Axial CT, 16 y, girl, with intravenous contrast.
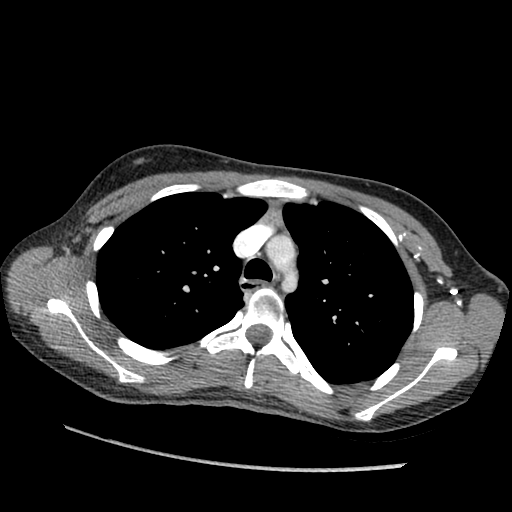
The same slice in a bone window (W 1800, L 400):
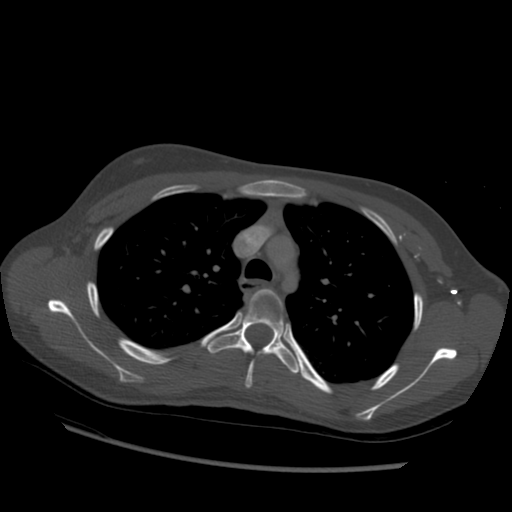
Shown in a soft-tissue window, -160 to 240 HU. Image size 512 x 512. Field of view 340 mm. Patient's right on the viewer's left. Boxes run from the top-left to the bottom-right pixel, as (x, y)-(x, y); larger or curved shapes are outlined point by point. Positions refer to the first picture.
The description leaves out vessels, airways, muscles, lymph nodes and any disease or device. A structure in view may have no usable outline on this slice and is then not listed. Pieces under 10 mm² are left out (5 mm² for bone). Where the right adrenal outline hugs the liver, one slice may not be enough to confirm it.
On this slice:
[{"structure": "right breast", "location": ["outline (164, 144) (189, 147) (224, 156) (230, 160) (230, 164) (226, 168) (157, 171) (134, 179) (91, 203) (84, 200) (83, 192) (114, 160) (139, 148)"]},
{"structure": "right lung", "location": ["outline (184, 192) (212, 192) (225, 199) (259, 199) (267, 207) (254, 223) (235, 236) (231, 244) (242, 262) (237, 283) (243, 294) (243, 305) (226, 323) (195, 341) (154, 349) (129, 338) (104, 313) (96, 285) (97, 258) (101, 248) (128, 218) (156, 200)"]},
{"structure": "esophagus", "location": ["outline (241, 280) (258, 281) (264, 283) (265, 285) (261, 288) (252, 291) (244, 291) (240, 287)"]},
{"structure": "vertebral canal", "location": ["outline (257, 323) (265, 324) (270, 328) (272, 332) (269, 341) (261, 346) (253, 345) (249, 342) (246, 337) (246, 332) (248, 328) (251, 325)"]},
{"structure": "thymus", "location": ["outline (271, 206) (280, 207) (281, 218) (285, 228) (276, 223) (258, 220) (267, 212)"]},
{"structure": "left lung", "location": ["outline (322, 202) (344, 206) (374, 224) (390, 242) (411, 285) (413, 320) (409, 333) (393, 362) (368, 379) (341, 383) (325, 379) (294, 336) (286, 309) (286, 297) (298, 289) (300, 282) (300, 248) (286, 226) (284, 208) (287, 204) (317, 206) with a hole (322, 277) (330, 281) (326, 286) (319, 280) with a hole (334, 313) (338, 316) (335, 325) (329, 318)"]},
{"structure": "bone", "location": ["outline (50, 299) (60, 299) (64, 301) (83, 333) (98, 349) (119, 366) (134, 374) (141, 376) (143, 379) (137, 384) (126, 385) (121, 382) (119, 378) (119, 373) (113, 364) (90, 346) (80, 333) (75, 323) (67, 315) (59, 312) (52, 313) (48, 309) (47, 302)", "outline (88, 282) (92, 282) (95, 285) (97, 291) (99, 313) (98, 317) (93, 312) (88, 300) (86, 291) (86, 285)", "outline (108, 227) (111, 227) (113, 229) (110, 236) (99, 248) (94, 249) (93, 245) (96, 237) (104, 228)", "outline (121, 338) (127, 339) (146, 349) (160, 353) (165, 357) (171, 359) (162, 364) (148, 364) (145, 362) (141, 362) (128, 355) (120, 347) (118, 341)", "outline (173, 185) (195, 185) (197, 187) (193, 190) (170, 193) (152, 199) (152, 197) (160, 190)", "outline (264, 288) (276, 294) (281, 301) (281, 308) (277, 300) (267, 294) (261, 295) (253, 303) (254, 307) (257, 309) (264, 305) (273, 313) (277, 321) (281, 316) (284, 324) (289, 324) (293, 338) (311, 366) (329, 386) (331, 393) (318, 389) (303, 378) (299, 372) (292, 373) (275, 354) (258, 353) (273, 335) (271, 328) (264, 323) (252, 324) (245, 331) (245, 337) (253, 353) (244, 352) (239, 348) (221, 349) (210, 353) (206, 347) (201, 345) (204, 337) (228, 323) (238, 312) (244, 316) (248, 311) (250, 298) (258, 290) with a hole (240, 324) (241, 327) (234, 332) (217, 335) with a hole (282, 337) (292, 348) (292, 353) (280, 339)", "outline (268, 179) (280, 180) (299, 186) (304, 189) (305, 195) (300, 198) (283, 196) (262, 196) (244, 194) (239, 190) (241, 186) (246, 184)", "(245, 360)-(254, 387)", "outline (439, 347) (454, 348) (457, 354) (452, 360) (441, 359) (434, 362) (412, 386) (383, 403) (374, 411) (372, 416) (368, 420) (356, 417) (355, 414) (382, 402) (386, 398) (411, 383) (424, 370)", "outline (361, 208) (367, 208) (379, 215) (390, 227) (397, 243) (394, 243) (388, 235) (362, 211)", "outline (394, 364) (397, 364) (399, 366) (395, 375) (380, 388) (375, 390) (371, 389) (376, 380)", "outline (416, 293) (418, 293) (422, 298) (423, 308) (421, 321) (415, 330) (414, 295)"]},
{"structure": "body surface (skin)", "location": ["outline (158, 144) (189, 146) (258, 164) (374, 180) (404, 190) (430, 207) (509, 293) (489, 359) (465, 400) (418, 425) (390, 433) (362, 435) (235, 407) (113, 403) (82, 389) (31, 354) (17, 340) (10, 325) (1, 296) (1, 261) (25, 237) (66, 212) (111, 162) (132, 150)"]}]